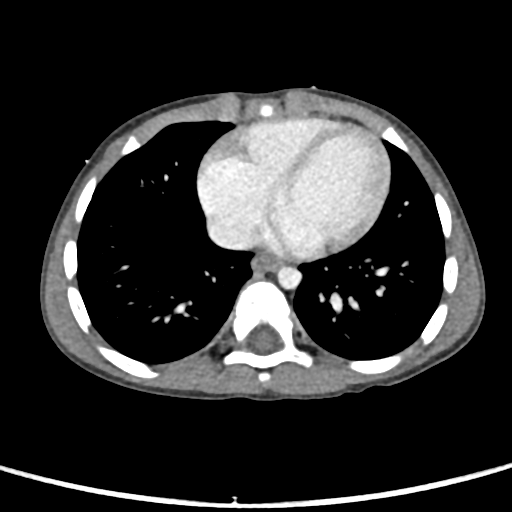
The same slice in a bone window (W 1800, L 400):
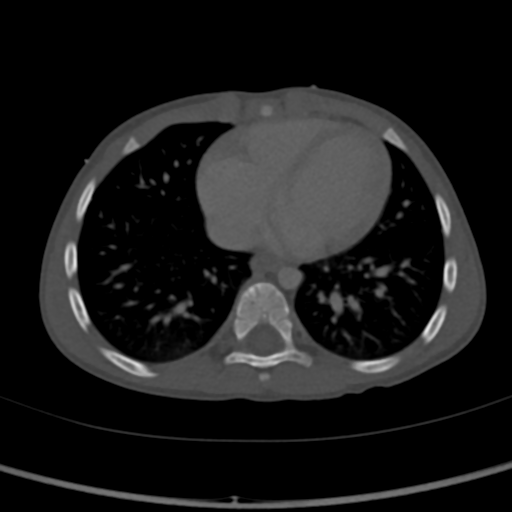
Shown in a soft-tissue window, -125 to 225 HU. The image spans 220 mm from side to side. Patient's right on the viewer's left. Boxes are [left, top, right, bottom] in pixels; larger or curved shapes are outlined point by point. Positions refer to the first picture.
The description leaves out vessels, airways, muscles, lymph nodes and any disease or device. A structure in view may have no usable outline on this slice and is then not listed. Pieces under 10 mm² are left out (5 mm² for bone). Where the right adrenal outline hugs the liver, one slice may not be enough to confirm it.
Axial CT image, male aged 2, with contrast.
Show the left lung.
Outline 388,144 413,163 433,199 443,239 441,291 433,312 410,343 388,355 356,359 317,342 300,320 294,300 304,280 302,265 325,261 349,250 379,221 392,191 392,160 with a hole 368,256 374,259 376,267 386,264 393,267 385,278 365,278 363,274 369,270 368,264 364,264 361,270 355,267 with a hole 407,258 410,265 403,269 406,274 403,278 397,272 399,264 with a hole 379,282 388,288 386,298 377,298 373,293 with a hole 336,283 343,295 351,293 359,300 362,308 359,320 347,308 333,324 329,319 332,315 330,307 317,301 316,295 320,290 328,294.
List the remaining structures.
- Spinal canal: outline 259,326 271,327 278,336 279,342 276,349 269,353 258,353 254,351 250,346 250,335 253,330
- Right lung: outline 197,122 221,122 231,126 201,156 195,172 195,193 209,240 224,250 250,254 251,273 239,287 226,318 204,345 175,359 143,361 113,346 92,322 78,281 78,239 96,188 118,162 168,126 with a hole 188,298 193,302 187,308 191,315 189,318 177,316 166,325 161,320 151,321
- Heart: outline 284,120 321,120 360,126 378,140 389,160 387,193 370,226 345,247 310,261 291,262 255,249 219,245 208,233 206,214 198,194 200,163 220,138 247,124
- Esophagus: [259, 255, 281, 272]
- Skeleton: [63, 241, 76, 278]; [68, 287, 89, 331]; [75, 178, 95, 221]; outline 100,348 112,350 132,360 137,361 143,364 156,375 153,377 141,377 131,374 118,367 106,358 100,351; [122, 137, 139, 153]; outline 257,282 268,282 283,295 289,308 287,317 292,323 292,344 296,350 310,358 311,363 308,366 290,360 267,367 225,362 225,358 235,351 267,356 281,351 286,346 279,332 268,321 261,319 242,339 239,340 236,337 234,331 236,306 242,292; outline 396,356 399,357 399,361 389,369 382,372 365,373 357,371 351,367 353,362 380,360; [382, 127, 407, 150]; [422, 305, 446, 343]; [435, 194, 451, 236]; [444, 257, 457, 292]
- Outer skin contour: outline 293,87 332,90 389,112 417,136 435,159 463,212 481,263 484,308 471,338 447,359 403,381 319,399 165,396 113,383 67,357 50,336 42,316 42,263 58,212 76,177 97,147 126,121 169,102 218,92 261,92